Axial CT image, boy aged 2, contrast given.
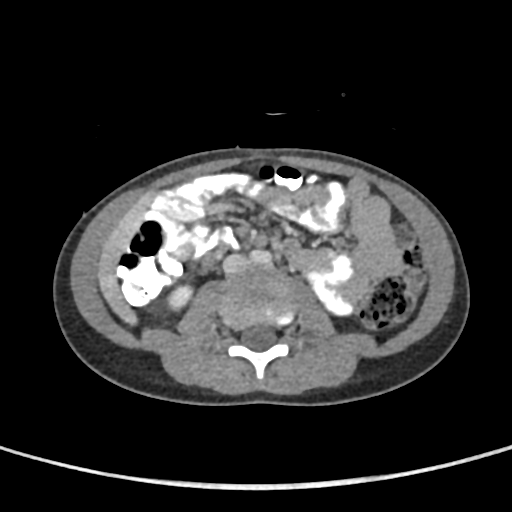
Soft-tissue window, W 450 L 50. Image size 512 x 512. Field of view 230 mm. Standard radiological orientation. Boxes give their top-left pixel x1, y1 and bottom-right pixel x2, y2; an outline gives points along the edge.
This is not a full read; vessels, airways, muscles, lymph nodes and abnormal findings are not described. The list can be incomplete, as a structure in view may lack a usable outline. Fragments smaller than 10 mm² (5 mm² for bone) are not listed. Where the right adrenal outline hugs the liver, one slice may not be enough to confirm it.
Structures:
| Structure | Location |
|---|---|
| Liver | outline [152, 190, 154, 194, 151, 201, 118, 253, 114, 265, 114, 274, 119, 291, 135, 316, 136, 321, 130, 323, 123, 319, 105, 298, 98, 279, 98, 265, 103, 246, 119, 220, 142, 196] |
| Small bowel | outline [224, 173, 246, 174, 266, 185, 280, 186, 288, 191, 331, 180, 341, 183, 353, 178, 365, 180, 370, 192, 389, 205, 390, 225, 397, 243, 400, 267, 376, 278, 358, 301, 352, 315, 333, 315, 302, 274, 270, 244, 270, 237, 274, 235, 284, 243, 314, 250, 328, 248, 328, 239, 230, 188, 209, 201, 227, 202, 246, 211, 217, 213, 207, 216, 204, 221, 212, 229, 229, 226, 240, 248, 230, 248, 206, 274, 192, 271, 167, 251, 162, 222, 155, 217, 143, 216, 159, 190, 200, 176] |
| Large bowel | outline [147, 219, 154, 219, 161, 223, 165, 250, 170, 257, 181, 263, 183, 272, 177, 280, 166, 285, 151, 301, 141, 306, 133, 306, 122, 292, 117, 275, 117, 262, 140, 223]; x1=257 y1=163 x2=322 y2=190; outline [399, 222, 406, 224, 417, 237, 425, 262, 426, 280, 411, 315, 405, 321, 383, 329, 370, 330, 359, 321, 356, 309, 377, 280, 402, 268, 395, 231, 395, 226] |
| Right kidney | x1=167 y1=285 x2=193 y2=309 |
| Bone | outline [277, 344, 285, 344, 288, 347, 288, 351, 284, 356, 277, 356, 271, 359, 264, 366, 263, 375, 261, 378, 257, 376, 256, 368, 249, 359, 239, 355, 231, 356, 228, 352, 228, 349, 231, 346, 239, 345, 253, 352, 260, 353, 267, 351]; x1=277 y1=314 x2=291 y2=323 |
| Body surface (skin) | outline [224, 148, 311, 149, 338, 153, 377, 166, 423, 194, 453, 231, 469, 286, 469, 305, 463, 328, 445, 356, 418, 378, 387, 393, 348, 403, 305, 407, 273, 404, 204, 406, 165, 401, 116, 385, 86, 365, 66, 340, 54, 307, 54, 273, 71, 230, 91, 207, 135, 176, 182, 156] |